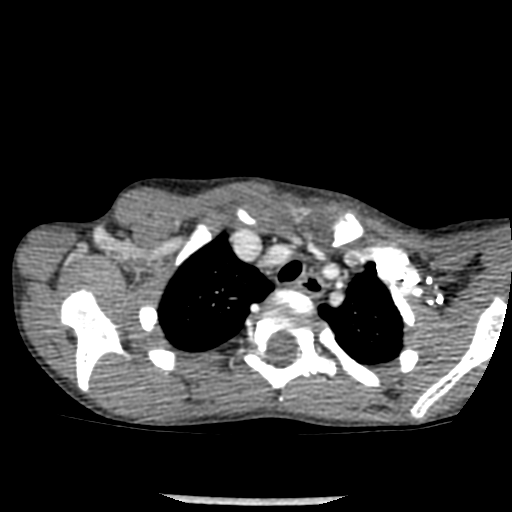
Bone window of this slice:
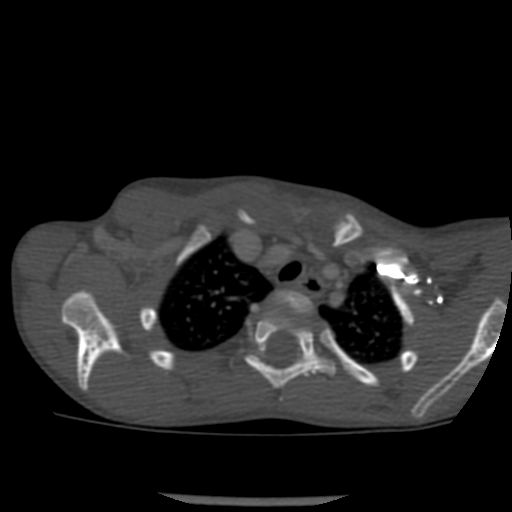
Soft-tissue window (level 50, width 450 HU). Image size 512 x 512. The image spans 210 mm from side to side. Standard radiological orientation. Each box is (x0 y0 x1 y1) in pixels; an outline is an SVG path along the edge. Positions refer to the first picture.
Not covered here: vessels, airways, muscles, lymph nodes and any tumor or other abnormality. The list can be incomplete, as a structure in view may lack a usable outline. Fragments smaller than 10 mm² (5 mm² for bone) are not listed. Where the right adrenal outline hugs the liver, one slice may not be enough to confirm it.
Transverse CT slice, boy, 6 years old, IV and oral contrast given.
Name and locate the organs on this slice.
Right lung: outline M221 234L227 237L234 254L256 268L272 288L261 301L249 306L241 328L225 342L202 351L180 349L167 339L160 325L158 309L162 295L178 268Z
Spinal canal: (266 333 297 363)
Esophagus: (296 273 325 297)
Left lung: outline M369 268L389 295L401 322L400 346L397 353L389 359L376 362H364L353 357L338 342L336 333L323 317L326 308L337 309L344 303L352 281Z
Bones: outline M82 289L91 292L100 310L116 326L119 344L126 354L109 351L101 355L92 368L86 390L78 385L76 371L78 337L71 326L61 321L62 304L71 294Z; (139 306 156 331); (149 349 174 370); (176 225 211 264); (238 209 254 224); outline M274 310L276 311L272 317L287 318L293 328H308L311 331L315 352L320 357L334 362L336 370L332 375L320 371L314 374L311 372L308 376L300 374L282 387H273L246 362L244 357L248 354H255L258 350L257 344L251 339L256 330L257 322L266 313Z with a hole M278 329H285L293 334L302 350V356L291 366L283 369L269 366L259 357L265 349L267 338Z; (275 290 312 313); outline M326 327L330 330L333 339L337 345L351 359L372 372L377 377L378 385L367 386L354 378L344 369L338 357L320 340V334Z; (332 213 362 246); (390 288 414 325); (399 349 418 372); outline M496 297L505 304V309L490 355L463 374L426 409L421 417L414 416L411 409L419 398L430 387L447 375L460 362L469 349L480 316Z
Skin surface: outline M228 176L264 177L340 192L415 225L436 226L473 219H496L510 224L511 279L507 300L510 308L481 376L455 412L441 421L411 430L335 428L276 419L182 427L139 426L113 421L90 411L44 371L24 343L14 314L12 268L16 250L24 237L48 223L92 218L103 212L126 188L143 180Z